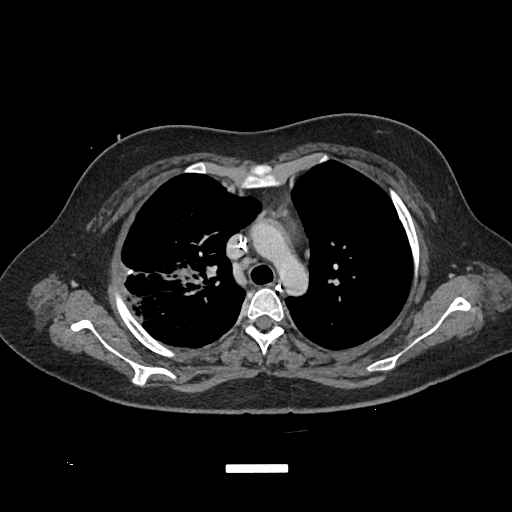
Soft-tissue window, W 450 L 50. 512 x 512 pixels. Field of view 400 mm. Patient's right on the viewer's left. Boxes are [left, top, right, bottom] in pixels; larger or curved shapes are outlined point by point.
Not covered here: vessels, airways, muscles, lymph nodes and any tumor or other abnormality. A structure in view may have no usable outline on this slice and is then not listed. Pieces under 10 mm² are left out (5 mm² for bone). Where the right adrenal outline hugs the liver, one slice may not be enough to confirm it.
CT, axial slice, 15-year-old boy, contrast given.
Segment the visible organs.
Spinal canal: [256, 315, 271, 329]
Right lung: outline 182,174 204,174 228,194 252,198 260,206 255,216 225,242 224,255 231,265 231,277 244,292 239,312 226,331 199,347 172,345 153,336 144,325 150,318 143,309 144,300 152,294 133,293 126,283 131,276 137,278 142,275 145,280 151,280 156,274 163,281 183,288 183,296 193,296 218,277 218,265 206,265 202,271 193,267 195,261 190,263 183,257 175,261 169,271 143,271 129,267 122,260 124,242 140,209 163,184 with a hole 212,231 217,233 201,246 190,243 199,241 205,233 with a hole 199,249 204,253 204,258 197,255 with a hole 217,278 221,283 216,287 213,282; 88.5 cm²
Left lung: outline 329,160 363,175 387,195 411,252 411,282 399,312 372,337 340,349 330,349 309,339 294,322 286,304 287,298 298,298 308,291 312,254 310,239 292,200 292,191 307,172 with a hole 333,263 340,266 333,270 331,268 with a hole 329,277 337,277 340,284 329,284 326,281; 101.8 cm²
Esophagus: [272, 280, 284, 295]
Bones: outline 83,319 88,320 101,339 123,357 141,366 164,368 169,371 174,377 170,377 164,373 151,373 142,384 135,383 133,381 135,370 130,363 109,350 92,330 83,327 77,331 74,331 71,328 72,324; outline 117,297 119,297 132,317 141,327 161,346 170,351 172,355 163,355 153,351 144,345 132,333 120,315 116,302; [186, 163, 205, 172]; [244, 176, 276, 187]; outline 249,326 252,326 261,334 269,333 276,326 280,327 283,330 283,332 267,345 266,351 265,353 263,353 257,341 245,330; [247, 288, 283, 320]; [254, 166, 269, 174]; outline 457,297 462,297 467,301 470,304 470,308 467,310 451,311 431,333 419,339 411,347 399,355 392,367 388,369 368,369 369,366 377,361 397,355 415,340 429,331 440,320 450,306 450,304; outline 391,192 394,192 401,200 411,218 417,238 417,247 419,254 417,267 412,247 408,238 408,234 400,219 398,211 392,199
Skin surface: outline 332,114 380,116 406,124 423,134 445,158 475,216 511,243 510,353 413,395 378,405 324,413 225,415 158,411 108,401 40,371 1,340 1,272 52,224 89,165 118,139 168,125 254,132